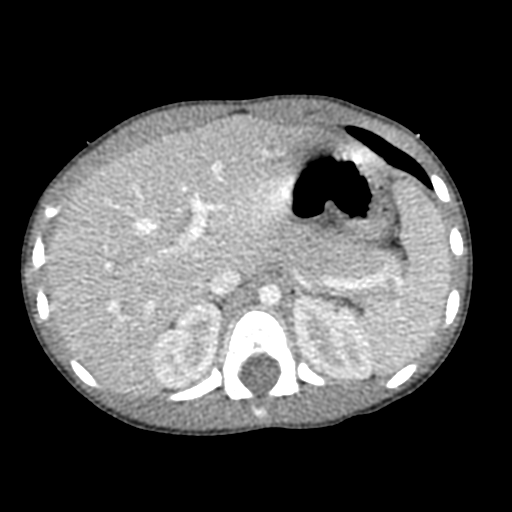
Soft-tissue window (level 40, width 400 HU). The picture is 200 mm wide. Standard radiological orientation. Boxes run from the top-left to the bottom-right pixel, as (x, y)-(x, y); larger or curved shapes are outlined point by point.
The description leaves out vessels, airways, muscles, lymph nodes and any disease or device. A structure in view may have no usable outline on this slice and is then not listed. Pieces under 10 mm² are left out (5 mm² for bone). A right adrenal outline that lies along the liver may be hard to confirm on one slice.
CT, axial slice, boy, younger than 2 years, IV and oral contrast given.
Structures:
Spinal canal: outline (255, 354) (263, 354) (270, 356) (277, 362) (279, 366) (279, 376) (276, 382) (271, 388) (265, 392) (256, 392) (248, 388) (243, 384) (239, 376) (239, 369) (242, 363) (247, 358)
Left lung: outline (351, 126) (367, 130) (379, 136) (412, 158) (426, 174) (429, 185) (427, 185) (409, 172) (387, 162) (379, 154) (353, 136) (347, 129)
Liver: outline (236, 115) (284, 126) (316, 125) (339, 139) (313, 146) (294, 165) (279, 232) (256, 273) (229, 294) (202, 293) (176, 312) (151, 338) (147, 361) (155, 385) (143, 393) (111, 389) (87, 368) (68, 344) (52, 305) (47, 260) (62, 209) (73, 190) (106, 164) (174, 132) (197, 129)
Spleen: outline (403, 180) (422, 192) (439, 215) (448, 247) (448, 288) (441, 318) (427, 348) (398, 369) (378, 375) (376, 351) (363, 317) (371, 296) (400, 298) (409, 289) (409, 254) (399, 234) (401, 217) (392, 191) (392, 185)
Stomach: outline (324, 148) (354, 154) (381, 173) (398, 213) (398, 230) (391, 244) (365, 243) (331, 226) (299, 221) (286, 214) (296, 168) (305, 158)
Pancreas: outline (283, 220) (320, 226) (357, 244) (397, 249) (405, 260) (403, 278) (388, 295) (365, 308) (342, 296) (313, 292) (294, 272) (280, 269) (272, 260) (274, 235)
Right adrenal gland: (207, 295)-(221, 303)
Left adrenal gland: (290, 274)-(301, 294)
Right kidney: outline (200, 303) (213, 304) (220, 315) (219, 330) (209, 366) (203, 373) (181, 387) (166, 387) (156, 378) (150, 366) (149, 355) (152, 344) (160, 333) (176, 328) (177, 318) (185, 309)
Left kidney: outline (301, 295) (311, 295) (344, 306) (354, 315) (365, 332) (370, 349) (371, 368) (366, 378) (350, 379) (328, 375) (313, 367) (304, 358) (298, 347) (294, 321) (295, 303)
Skeleton: (32, 238)-(45, 267); (37, 290)-(50, 319); (71, 360)-(96, 386); (170, 368)-(221, 400); outline (253, 310) (269, 314) (283, 328) (286, 343) (294, 361) (295, 381) (298, 387) (297, 391) (291, 394) (279, 396) (270, 394) (278, 381) (281, 369) (279, 362) (265, 351) (252, 353) (239, 366) (238, 379) (251, 393) (250, 397) (233, 399) (225, 390) (223, 366) (230, 337) (237, 322); (298, 363)-(324, 385); (386, 364)-(415, 387); (432, 175)-(449, 201); (445, 290)-(459, 324); (449, 228)-(463, 255)
Outer skin contour: outline (278, 94) (329, 96) (387, 118) (412, 133) (442, 165) (459, 192) (471, 237) (472, 284) (461, 331) (446, 358) (419, 387) (385, 407) (331, 425) (224, 435) (177, 435) (125, 423) (79, 393) (51, 362) (34, 333) (23, 299) (20, 275) (22, 244) (32, 210) (48, 183) (73, 156) (113, 126) (138, 113) (181, 101)